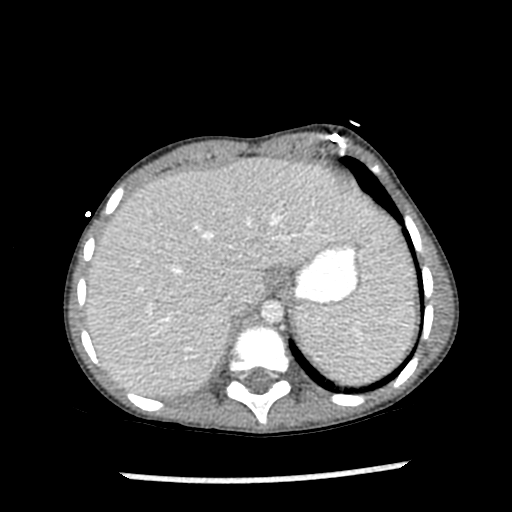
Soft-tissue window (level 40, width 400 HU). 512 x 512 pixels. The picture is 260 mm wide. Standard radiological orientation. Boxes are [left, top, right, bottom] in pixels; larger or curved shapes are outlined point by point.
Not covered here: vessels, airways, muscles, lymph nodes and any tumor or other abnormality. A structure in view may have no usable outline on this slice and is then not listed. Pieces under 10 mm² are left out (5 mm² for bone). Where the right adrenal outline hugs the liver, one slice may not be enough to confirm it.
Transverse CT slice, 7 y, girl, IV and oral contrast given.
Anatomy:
| Label | Position |
|---|---|
| Liver | outline 253,157 310,164 337,174 369,201 372,206 370,218 348,239 321,244 296,264 264,270 262,297 232,317 221,360 199,388 173,395 150,395 121,386 109,376 100,361 87,313 92,260 110,219 129,196 150,182 |
| Spinal canal | outline 258,368 267,371 270,375 270,382 265,388 252,388 246,383 246,377 248,374 |
| Esophagus | outline 276,269 284,270 287,273 287,282 286,286 281,291 278,293 273,293 270,291 267,285 267,276 271,271 |
| Stomach | outline 354,238 357,238 360,267 360,282 356,292 348,299 332,305 294,302 289,294 289,278 292,269 300,265 319,247 |
| Spleen | outline 378,210 391,217 409,251 419,306 418,329 409,352 389,372 365,385 343,385 329,377 303,351 292,330 290,313 298,305 337,306 359,291 362,284 361,232 |
| Left lung | outline 294,349 311,367 311,371 307,371 303,367 297,359 293,351; outline 347,157 360,162 377,179 377,181 387,193 387,195 397,209 399,215 398,219 362,188 353,171 344,162 344,159 |
| Bones | [77, 279, 86, 305]; [81, 331, 97, 363]; [83, 238, 94, 260]; [106, 188, 123, 213]; [128, 393, 162, 411]; outline 282,380 288,383 290,388 289,391 276,399 270,405 266,413 266,420 264,423 262,423 257,418 254,412 245,403 230,397 227,391 228,386 235,381 241,384 250,393 261,395 268,392 275,383; outline 260,327 273,330 281,339 284,350 283,354 287,359 285,370 268,369 261,365 256,365 249,369 231,369 232,362 243,361 235,349 240,335 248,329; [332, 394, 363, 406]; [394, 358, 417, 387]; [405, 216, 422, 251]; [422, 267, 433, 296]; [423, 305, 433, 338] |
| Skin surface | outline 310,124 344,126 365,140 389,166 433,232 453,274 458,298 457,328 443,359 409,394 375,415 356,423 311,433 253,437 200,431 136,417 114,405 83,372 70,347 64,324 64,288 70,262 80,236 99,204 130,167 168,144 211,135 258,136 |